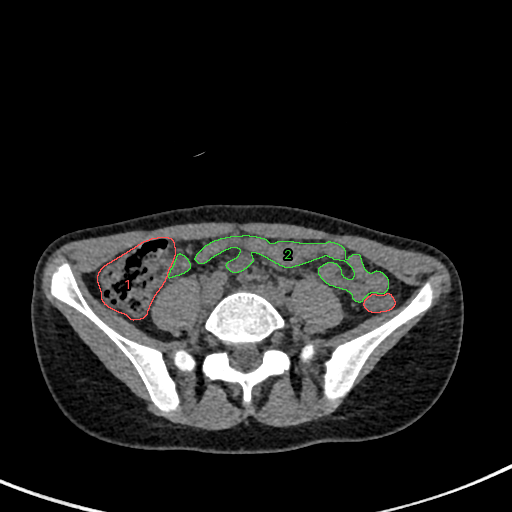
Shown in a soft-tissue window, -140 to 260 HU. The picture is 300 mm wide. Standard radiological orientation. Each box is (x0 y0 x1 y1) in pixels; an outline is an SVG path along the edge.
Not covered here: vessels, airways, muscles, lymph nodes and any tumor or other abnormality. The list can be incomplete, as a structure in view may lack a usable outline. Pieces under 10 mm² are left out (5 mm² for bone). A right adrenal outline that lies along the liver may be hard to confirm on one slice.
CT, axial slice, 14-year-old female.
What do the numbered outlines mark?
1: large intestine
2: small intestine
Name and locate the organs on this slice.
The small intestine is at outline M179 253L184 255L188 259L190 263V268L184 273L169 278L168 274L170 269L174 263L177 254Z; outline M242 235L264 238L270 243H337L344 248L346 259L352 254H359L368 272H382L388 279V288L384 293L371 292L362 301H355L348 291L329 285L318 274L320 266L333 262L340 267L344 277L351 279L354 275L352 268L345 261L326 255L299 265L284 267L252 252L253 261L238 272L230 271L225 265L238 255L240 250L236 247L226 249L204 263H198L194 259L210 242Z. Large intestine at outline M157 237L171 238L174 242L175 255L165 281L154 296L147 314L143 318L133 320L104 304L97 275L107 263L141 242Z; (363 293 395 312). The skeleton is at outline M64 264L69 266L88 307L102 322L122 337L160 352L178 399L174 409L166 411L157 406L135 366L117 344L85 314L52 294V276Z; (175 350 194 371); outline M269 350H277L284 353L289 361L288 367L281 373L271 374L254 384L251 387L249 401L244 400V390L239 382L228 381L220 378L212 379L206 375L203 368L204 361L207 356L215 353H225L228 359V365L231 368L243 374H248L256 370L262 364L264 354Z; outline M243 292L255 294L268 302L282 319L283 325L276 327L257 341L233 342L221 339L206 328V322L220 302L228 296Z; (302 346 312 358); outline M426 284H429L431 290L430 304L423 311L391 331L371 351L351 386L342 395L333 399L329 398L325 392L326 363L331 359L335 350L340 345L378 328L395 317L411 303Z. The outer skin contour is at outline M207 204H268L310 210L417 240L442 252L454 266L461 284L463 330L453 372L432 406L410 425L383 437L321 443L273 453L218 454L134 449L96 439L72 424L53 401L34 348L30 306L34 273L40 257L51 243L76 230Z.